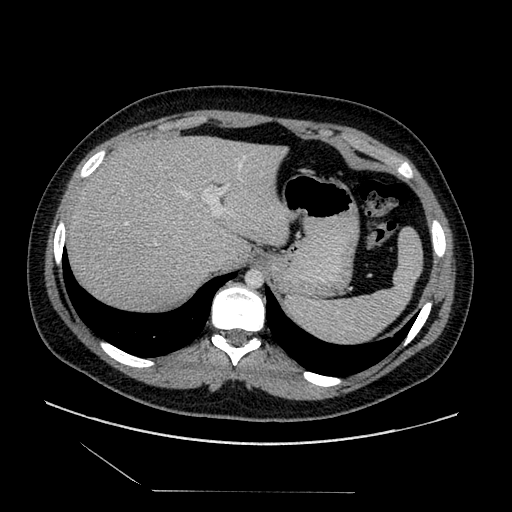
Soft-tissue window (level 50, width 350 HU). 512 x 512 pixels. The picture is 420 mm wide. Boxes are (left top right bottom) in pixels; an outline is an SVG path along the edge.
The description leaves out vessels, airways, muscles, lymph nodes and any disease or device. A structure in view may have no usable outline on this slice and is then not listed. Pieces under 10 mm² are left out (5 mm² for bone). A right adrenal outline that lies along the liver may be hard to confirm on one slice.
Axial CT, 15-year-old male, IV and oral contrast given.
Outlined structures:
[{"structure": "spinal canal", "location": ["outline M234 327H239L243 329L246 333L245 338L239 343H233L229 340L227 335L229 330Z"]},
{"structure": "right lung", "location": ["outline M65 260L77 284L92 298L110 308L136 314L171 312L183 306L207 282L219 276L231 277L216 289L201 330L188 343L162 355L143 357L117 347L84 322L66 288Z"], "area": "39.0 cm²"},
{"structure": "left lung", "location": ["outline M267 292L273 295L284 315L298 328L328 344L337 346L373 344L392 338L406 325L409 327L405 336L376 363L344 375L317 373L301 365L272 334L266 316Z"], "area": "26.5 cm²"},
{"structure": "esophagus", "location": ["outline M257 251H264L268 253V258L262 267H250L248 264V259L252 254Z"], "area": "1.9 cm²"},
{"structure": "liver", "location": ["outline M192 136L288 149L274 180L275 193L287 214V240L276 244L250 240L248 258L243 265L208 274L183 302L169 309L135 311L102 301L79 282L67 254L66 215L76 190L113 151L129 142L143 138Z"], "area": "198.9 cm²"},
{"structure": "spleen", "location": ["outline M405 226H411L419 236L423 265L409 300L393 321L368 341L353 344L322 339L296 322L284 301L287 294L336 300L372 294L391 287L398 267L399 233Z"], "area": "41.2 cm²"},
{"structure": "stomach", "location": ["outline M301 172L346 184L357 203L360 231L352 277L349 285L335 295L315 297L295 290L280 292L266 273L272 255L287 252L302 236V220L291 219L283 198L284 182Z"], "area": "56.2 cm²"},
{"structure": "large intestine", "location": ["outline M369 176H374L387 182H401L411 190V196L406 204L389 211L385 215L386 218L398 216L401 219L397 230L382 244L367 250L364 247L366 233V223L363 218L364 205L358 197L357 185L359 179Z"], "area": "17.3 cm²"},
{"structure": "bones", "location": ["outline M60 224L63 225L65 236L64 243L61 249V256L59 261H57L54 254V236Z", "outline M99 152H103L102 160L91 173L86 176H83L81 174L82 168L91 157Z", "outline M102 344H108L126 354L142 360H148L152 363L150 365L142 367L122 363L109 355L102 347Z", "outline M236 287L250 291L261 300L263 306V320L261 326L256 330H248L241 327L225 329L216 326L213 322V304L216 296L224 290Z", "outline M216 335L221 336L228 345L235 348L243 347L253 339L259 341L260 344L255 349L246 352L234 365L230 356L213 343L212 338Z", "outline M305 372L336 378L339 380V382L329 386H320L309 381L304 376Z", "(398 163 411 177)", "outline M427 303L430 304V309L425 321L416 334L406 343L405 342L411 328L422 308Z", "outline M435 221L441 227L445 238V248L441 255H438L436 253L433 245L432 225Z"]},
{"structure": "skin surface", "location": ["outline M212 85L253 86L350 100L391 116L425 145L461 213L473 256V287L463 328L448 358L429 378L382 403L334 419L308 423L220 421L164 413L125 399L63 363L43 342L30 309L26 262L34 216L53 175L86 135L125 106L167 90Z"]}]